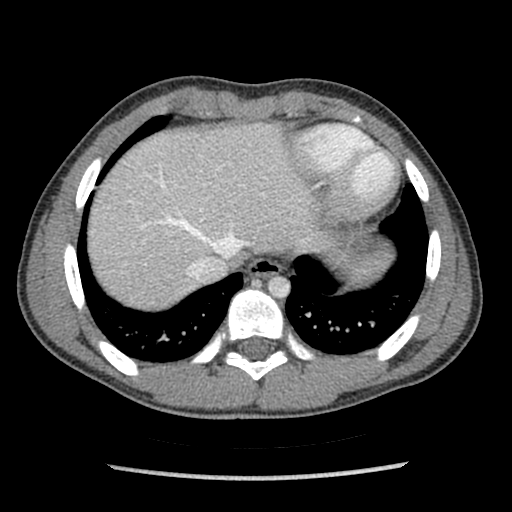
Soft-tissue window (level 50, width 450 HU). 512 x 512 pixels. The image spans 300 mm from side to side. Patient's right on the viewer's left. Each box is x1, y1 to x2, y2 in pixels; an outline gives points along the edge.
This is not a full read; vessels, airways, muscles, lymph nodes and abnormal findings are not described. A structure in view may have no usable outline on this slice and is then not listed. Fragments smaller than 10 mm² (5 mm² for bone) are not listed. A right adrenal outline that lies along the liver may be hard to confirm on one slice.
CT, axial slice, male, 12 years old, IV and oral contrast given.
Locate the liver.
Outline [256, 122, 272, 122, 281, 127, 303, 191, 326, 230, 340, 241, 339, 248, 317, 253, 293, 250, 255, 253, 236, 268, 230, 267, 220, 257, 202, 254, 183, 270, 187, 277, 201, 283, 201, 286, 168, 307, 137, 309, 111, 297, 92, 270, 87, 228, 94, 198, 113, 167, 138, 142, 162, 130, 207, 131].
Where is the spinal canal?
At x1=244 y1=336 x2=269 y2=359.
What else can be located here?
- Right lung: outline [83, 230, 91, 275, 102, 293, 122, 308, 144, 314, 161, 314, 178, 307, 199, 290, 233, 274, 241, 276, 241, 286, 231, 294, 219, 324, 196, 351, 176, 358, 130, 355, 102, 330, 88, 304, 78, 264, 78, 243] with a hole [134, 329, 138, 331, 136, 336, 124, 335] with a hole [162, 329, 172, 339, 156, 346, 154, 341] with a hole [182, 329, 187, 333, 184, 340, 178, 345, 177, 341, 181, 338, 179, 332]; outline [156, 117, 162, 117, 163, 124, 155, 131, 133, 142, 124, 151, 120, 153, 118, 157, 108, 166, 110, 160, 117, 150, 139, 128, 141, 128, 148, 121]
- Esophagus: x1=248 y1=258 x2=281 y2=275
- Left lung: outline [409, 184, 421, 206, 427, 230, 423, 283, 415, 302, 393, 331, 375, 343, 367, 343, 357, 350, 347, 348, 335, 352, 314, 347, 300, 336, 286, 313, 286, 301, 292, 291, 291, 278, 297, 275, 297, 260, 306, 258, 315, 262, 332, 279, 335, 288, 324, 295, 328, 298, 378, 287, 392, 276, 400, 258, 396, 242, 383, 225, 397, 210] with a hole [329, 319, 341, 328, 339, 332, 328, 330]
- Heart: outline [328, 121, 342, 122, 362, 131, 390, 152, 399, 165, 399, 188, 393, 200, 374, 217, 352, 227, 338, 227, 318, 213, 302, 185, 288, 147, 288, 139, 298, 130]
- Spleen: x1=336 y1=234 x2=394 y2=287
- Skeleton: x1=64 y1=245 x2=83 y2=308; outline [96, 159, 99, 160, 100, 166, 93, 185, 94, 186, 89, 192, 82, 206, 77, 207, 76, 194, 79, 183, 87, 168]; outline [100, 342, 108, 343, 129, 358, 135, 364, 137, 373, 135, 375, 128, 375, 116, 368, 102, 353, 99, 346]; outline [218, 336, 220, 337, 220, 343, 216, 353, 208, 361, 195, 362, 194, 359]; outline [279, 351, 282, 352, 286, 358, 286, 361, 272, 368, 258, 379, 254, 379, 241, 368, 231, 365, 226, 361, 228, 354, 233, 352, 240, 355, 242, 358, 246, 359, 249, 362, 264, 362, 273, 354]; x1=228 y1=290 x2=282 y2=339; x1=289 y1=336 x2=311 y2=359; outline [413, 316, 417, 316, 418, 320, 413, 333, 407, 341, 392, 356, 383, 360, 379, 359, 379, 348, 387, 339]; outline [406, 160, 409, 160, 417, 168, 424, 179, 428, 189, 428, 198, 426, 200, 423, 200, 416, 191, 407, 173]; x1=426 y1=231 x2=440 y2=279
- Outer skin contour: outline [185, 75, 246, 83, 291, 78, 337, 82, 373, 97, 409, 128, 455, 194, 467, 220, 479, 264, 482, 286, 479, 321, 469, 341, 445, 367, 413, 385, 328, 413, 283, 419, 200, 419, 164, 413, 136, 403, 73, 369, 43, 346, 22, 314, 16, 288, 22, 246, 38, 199, 72, 149, 114, 105, 149, 84]